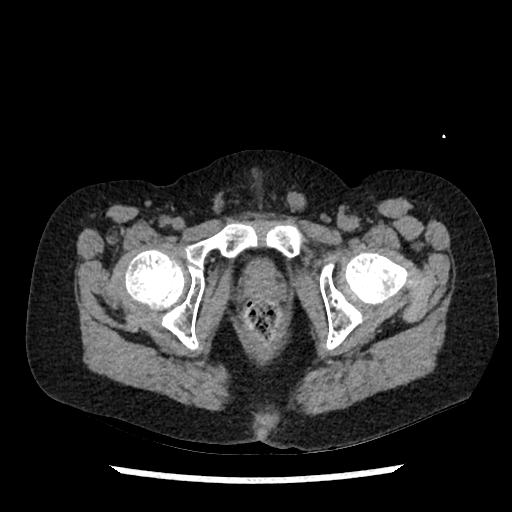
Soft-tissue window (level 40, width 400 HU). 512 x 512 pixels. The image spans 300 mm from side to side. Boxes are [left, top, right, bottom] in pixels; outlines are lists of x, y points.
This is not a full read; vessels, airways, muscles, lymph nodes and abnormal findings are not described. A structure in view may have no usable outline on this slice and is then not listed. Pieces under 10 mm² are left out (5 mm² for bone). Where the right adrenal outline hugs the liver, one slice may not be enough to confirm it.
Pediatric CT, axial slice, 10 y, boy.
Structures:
The right proximal femur is at outline 148,251 165,254 181,270 183,277 181,291 176,300 167,307 154,308 134,298 127,289 126,273 130,264 136,257. Rectum: [242, 295, 281, 348]. Urinary bladder at [245, 256, 276, 278]. Prostate: [245, 280, 277, 295]. The gonad (testis) is at [287, 192, 306, 209]. The left proximal femur is at [346, 253, 407, 302]; [407, 280, 413, 286]. The other bones are at outline 230,224 251,227 256,235 257,242 230,257 224,255 217,247 205,254 201,266 203,290 194,323 197,345 192,349 163,325 162,320 166,314 181,305 187,298 192,282 189,268 193,265 188,258 187,249 214,236; [266, 226, 299, 256]; outline 328,265 332,266 331,280 334,287 346,301 359,312 361,316 360,322 336,346 332,348 329,348 326,344 329,331 328,314 320,288 320,277 322,271. Skin surface at outline 259,149 303,156 350,183 388,169 428,172 451,183 469,200 483,223 493,253 498,327 487,363 463,401 363,443 307,452 261,443 223,446 180,441 81,411 55,400 40,387 26,352 26,314 38,245 56,208 69,195 86,186 114,180 167,184 229,154.